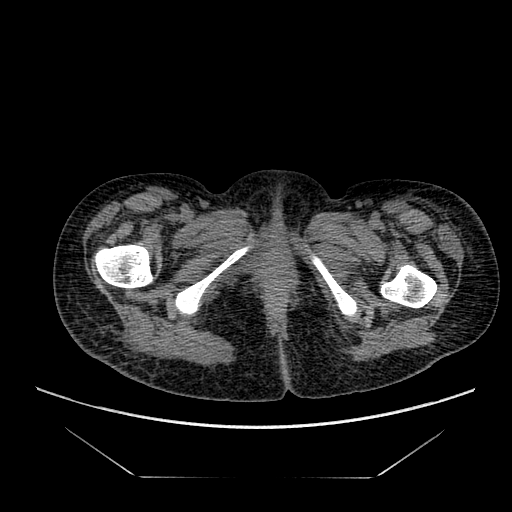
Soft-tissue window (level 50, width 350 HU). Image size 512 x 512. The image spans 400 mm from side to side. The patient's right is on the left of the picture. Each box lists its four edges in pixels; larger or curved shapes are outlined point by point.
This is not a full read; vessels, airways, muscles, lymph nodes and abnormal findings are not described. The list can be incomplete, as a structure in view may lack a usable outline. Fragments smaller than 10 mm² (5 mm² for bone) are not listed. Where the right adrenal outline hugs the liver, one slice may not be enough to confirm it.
Pediatric CT, axial slice, girl aged 15.
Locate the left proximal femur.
Outline (405, 265) (413, 267) (435, 282) (436, 290) (434, 294) (428, 301) (419, 307) (412, 307) (393, 301) (383, 296) (381, 293) (381, 286) (393, 280).
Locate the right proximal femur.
Outline (115, 246) (141, 246) (147, 251) (149, 270) (151, 273) (151, 280) (148, 283) (137, 287) (120, 287) (109, 283) (102, 277) (96, 264) (96, 254) (103, 249).
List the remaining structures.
Other bones: outline (241, 249) (245, 249) (243, 254) (222, 270) (207, 285) (199, 298) (197, 308) (193, 312) (185, 313) (178, 308) (176, 305) (176, 299) (181, 292) (207, 277) (233, 253); outline (315, 259) (320, 261) (336, 283) (354, 301) (355, 311) (353, 313) (347, 314) (341, 310) (331, 288) (314, 263)
Skin surface: outline (261, 170) (299, 172) (315, 180) (333, 196) (372, 180) (425, 182) (459, 196) (481, 220) (497, 262) (499, 296) (487, 328) (462, 350) (413, 377) (386, 387) (320, 399) (286, 395) (274, 401) (251, 403) (183, 397) (148, 387) (116, 372) (75, 342) (56, 306) (54, 257) (66, 221) (86, 195) (115, 178) (150, 173) (186, 176) (213, 192) (220, 192) (240, 178)